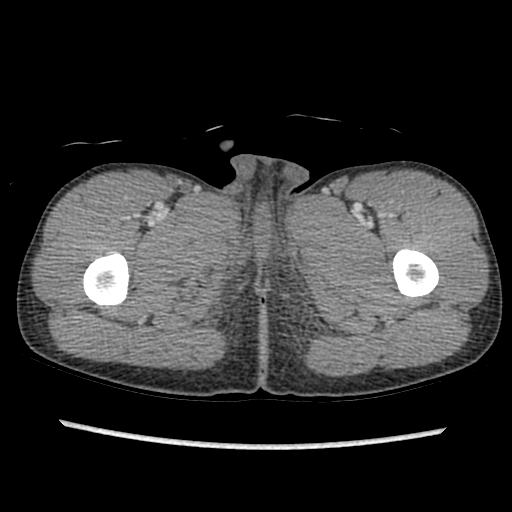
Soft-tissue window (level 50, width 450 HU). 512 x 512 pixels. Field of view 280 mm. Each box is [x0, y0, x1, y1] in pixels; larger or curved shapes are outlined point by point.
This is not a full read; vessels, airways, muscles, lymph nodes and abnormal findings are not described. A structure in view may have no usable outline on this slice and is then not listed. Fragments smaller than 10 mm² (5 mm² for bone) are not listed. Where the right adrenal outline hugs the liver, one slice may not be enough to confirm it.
Pediatric CT, axial slice, male, 7 years old, with intravenous contrast.
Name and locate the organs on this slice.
Gonads (testes): [238, 156, 255, 175]; [283, 165, 299, 180]; 1.5 cm². Bones: [83, 252, 128, 306]; [393, 249, 438, 296]. Skin surface: outline 236,154 281,158 297,164 313,176 351,166 415,161 434,166 457,180 481,212 499,269 501,320 489,348 478,360 459,371 371,395 299,397 251,393 188,397 144,391 97,379 48,361 27,345 17,318 18,277 40,217 60,188 90,168 116,162 168,166 220,184 230,176.